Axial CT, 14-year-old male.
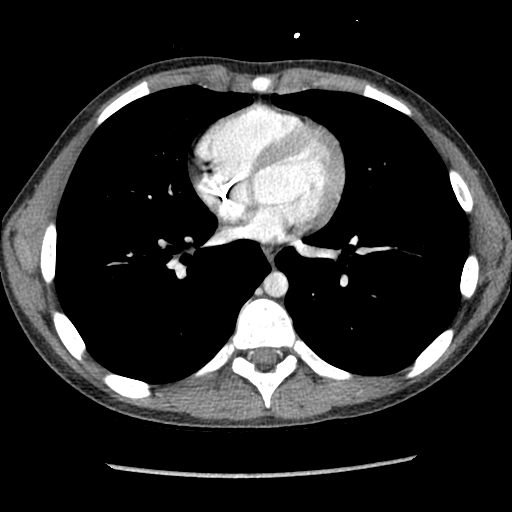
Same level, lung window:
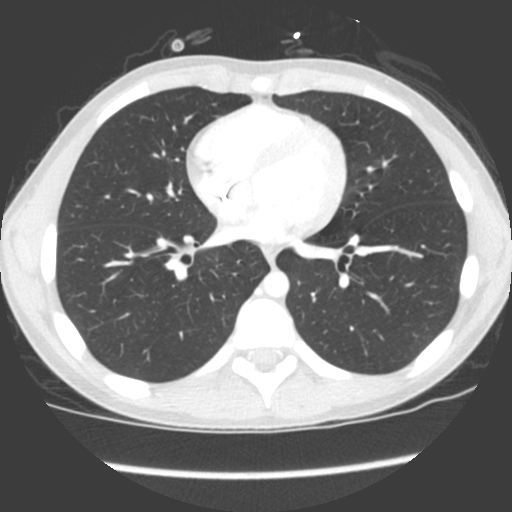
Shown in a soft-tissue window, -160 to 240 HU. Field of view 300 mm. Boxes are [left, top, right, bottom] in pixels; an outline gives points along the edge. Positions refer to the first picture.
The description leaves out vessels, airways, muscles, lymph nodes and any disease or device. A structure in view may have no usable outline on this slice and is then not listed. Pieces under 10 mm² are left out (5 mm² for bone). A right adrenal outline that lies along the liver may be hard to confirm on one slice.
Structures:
[{"structure": "spinal canal", "location": ["[251, 348, 279, 371]"]},
{"structure": "right lung", "location": ["outline 182,86 247,94 251,102 218,117 201,129 189,144 185,157 189,182 217,224 198,247 194,246 190,235 185,235 185,245 175,247 176,251 165,266 183,280 188,274 188,266 181,261 184,254 193,256 201,248 249,240 261,250 269,271 241,305 233,330 209,360 179,379 150,383 116,373 96,360 64,311 56,289 58,210 78,158 97,129 135,100 with a hole 159,237 173,245 160,250 157,247 with a hole 114,260 128,263 120,266 106,265"]},
{"structure": "left lung", "location": ["outline 307,90 355,94 380,102 406,116 423,133 443,163 453,195 465,216 467,255 459,275 457,308 444,329 410,363 390,373 355,373 329,363 300,336 286,306 290,282 276,264 279,252 292,248 303,258 325,258 334,262 342,253 341,247 323,247 306,241 330,221 342,199 346,185 346,157 340,140 323,123 304,113 279,107 272,100 275,94 285,96 with a hole 355,233 361,245 396,245 422,256 409,256 395,250 358,256 347,243 with a hole 340,273 350,277 344,288 339,285"]},
{"structure": "heart", "location": ["outline 255,104 276,106 309,118 329,131 341,148 344,184 337,205 321,227 293,241 266,243 237,235 195,191 197,171 193,153 201,137 216,121"]},
{"structure": "esophagus", "location": ["[265, 245, 277, 256]"]},
{"structure": "skeleton", "location": ["[41, 226, 55, 280]", "outline 56,314 60,314 67,318 81,338 84,346 80,352 79,358 75,357 68,350 58,334 54,321 54,317", "outline 143,82 146,83 148,90 147,93 129,101 103,120 99,120 102,112 111,103", "[106, 375, 148, 398]", "outline 259,299 270,300 285,312 290,320 294,343 302,342 320,360 346,372 347,376 339,379 316,372 294,349 293,344 278,347 260,345 238,348 234,346 220,366 199,373 224,347 233,344 242,311 247,303", "outline 290,355 293,356 296,360 295,366 291,372 274,389 269,399 270,404 267,407 258,388 246,377 235,372 232,368 234,360 239,357 253,364 254,370 258,373 274,373 278,364", "[253, 78, 269, 90]", "outline 366,86 369,86 397,100 403,104 409,110 409,112 406,113 378,99 365,95 364,92", "outline 447,331 450,331 452,334 450,342 443,353 424,370 415,375 410,376 409,374 416,365 416,361 422,352 441,334", "outline 452,172 455,172 463,180 470,193 472,205 468,210 462,207 453,189 450,179 450,174", "[460, 257, 478, 296]"]},
{"structure": "outer skin contour", "location": ["outline 177,56 215,56 252,62 321,59 357,64 405,85 436,108 457,130 485,168 510,216 511,272 509,296 480,340 453,369 413,397 368,415 274,429 215,429 167,425 116,413 79,392 44,361 25,335 1,290 1,217 64,129 90,101 130,72"]}]